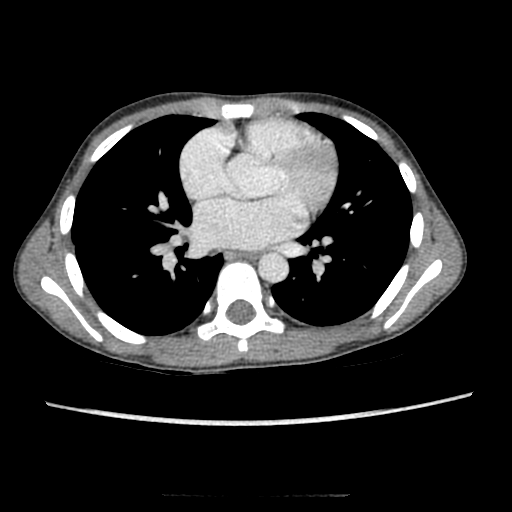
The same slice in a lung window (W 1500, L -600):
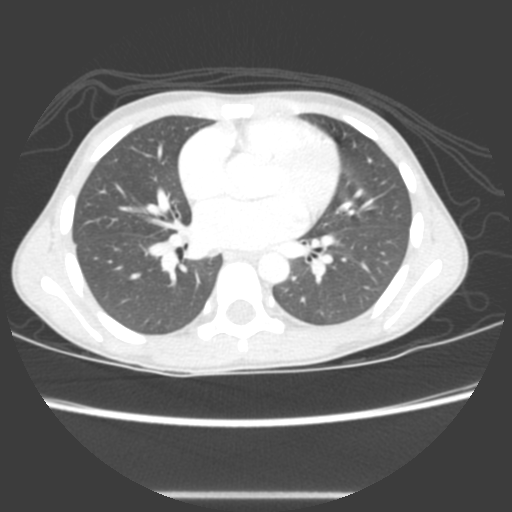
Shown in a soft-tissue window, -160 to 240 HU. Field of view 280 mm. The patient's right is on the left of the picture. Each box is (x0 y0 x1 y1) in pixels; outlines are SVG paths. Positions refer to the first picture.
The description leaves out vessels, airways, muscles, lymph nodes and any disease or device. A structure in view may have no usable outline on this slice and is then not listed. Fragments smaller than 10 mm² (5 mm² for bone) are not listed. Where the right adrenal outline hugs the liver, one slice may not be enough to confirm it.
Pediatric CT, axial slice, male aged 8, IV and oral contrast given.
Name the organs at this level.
Vertebral canal, right lung, left lung, heart and esophagus.
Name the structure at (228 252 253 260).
Esophagus.
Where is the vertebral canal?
At (226 300 254 326).
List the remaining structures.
- Right lung: outline M164 116H192L212 122L197 130L183 144L177 158L179 181L191 210V220L186 225L178 218L163 221L154 217L152 222L173 232L147 251L160 258L161 268L168 273L172 284L176 281V268L183 272L187 268L178 259V249L189 260L219 255L222 262L211 293L199 313L180 329L150 335L123 325L100 306L80 268L76 244L72 240V224L76 199L96 163L127 134Z with a hole M159 189L170 195V208L160 216H154L145 208L157 201Z
- Left lung: outline M307 113L341 120L374 141L397 167L411 201L409 239L399 268L367 310L331 325H314L294 317L278 304L272 294V287L288 277L290 262L295 258L321 249L309 262L317 282L332 261L326 252V248L335 242L332 235L315 237L308 243L301 239L329 204L340 174L336 144L315 125L301 118Z with a hole M345 201L352 203V214L339 209Z
- Heart: outline M270 115L299 118L335 144L338 177L328 204L297 237L250 251L204 252L193 249L190 245L192 209L179 174V159L184 145L199 130L212 124Z
- Bone: outline M45 276L54 281L62 289L72 305L89 326L101 336L100 341L89 333L70 307L60 297L48 293L41 286V280Z; (60 197 74 232); (65 254 82 294); outline M128 126L129 129L101 156L97 159L91 158L96 148L105 139L122 128Z; outline M102 313L140 336L143 341L141 343L136 344L126 342L116 337L100 321L99 315Z; outline M237 262L246 264L253 269L260 287V301L265 313L268 317L278 320L283 325L281 332L259 330L246 336L243 339L246 342L247 349L243 351L238 349V343L243 339L242 337L220 332L208 339H203L198 334V328L212 322L216 316L219 305L217 287L222 271L228 265Z with a hole M238 298L247 300L256 311V316L245 325L232 323L225 316L228 305Z; (222 104 253 118); (344 116 376 138); outline M404 266L407 267V273L404 282L387 306L378 315L374 316V310L379 299L397 273Z; outline M437 259L442 264L439 273L427 281L412 296L404 310L395 321L388 327H385V323L401 307L406 296L426 269Z; (400 163 416 191); (410 213 423 246)
- Body surface (skin): outline M171 92L320 93L347 100L376 115L405 143L461 236L465 248V269L456 287L425 318L402 334L340 357L302 365L209 374L153 371L94 353L66 338L20 295L14 280L18 250L90 132L111 113L128 104Z